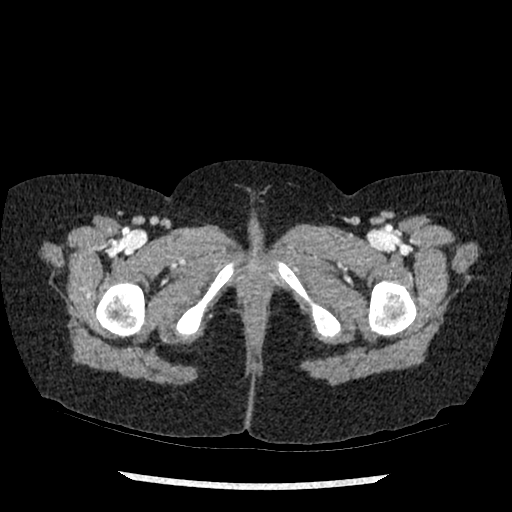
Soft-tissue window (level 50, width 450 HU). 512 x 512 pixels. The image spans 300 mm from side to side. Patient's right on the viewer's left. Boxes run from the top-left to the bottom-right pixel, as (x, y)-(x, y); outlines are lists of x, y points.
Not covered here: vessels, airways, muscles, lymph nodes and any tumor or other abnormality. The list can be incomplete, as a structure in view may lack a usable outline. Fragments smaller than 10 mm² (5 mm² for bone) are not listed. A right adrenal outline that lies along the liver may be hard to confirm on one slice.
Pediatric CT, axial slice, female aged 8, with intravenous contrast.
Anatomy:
- Right proximal femur: outline (117, 284) (136, 285) (141, 288) (143, 293) (144, 320) (140, 328) (131, 335) (120, 335) (115, 333) (102, 325) (96, 315) (98, 303) (106, 291) (111, 286); 7.0 cm²
- Left proximal femur: outline (380, 281) (397, 284) (404, 288) (415, 306) (415, 317) (411, 323) (402, 330) (391, 335) (380, 334) (374, 331) (370, 326) (369, 307) (372, 290) (374, 285); 7.0 cm²
- Other bones: outline (230, 263) (232, 264) (232, 274) (229, 279) (206, 304) (196, 331) (187, 335) (180, 333) (176, 328) (180, 318) (190, 308) (196, 305) (202, 299) (219, 272); outline (279, 262) (285, 264) (293, 272) (310, 301) (328, 311) (338, 321) (340, 329) (337, 333) (332, 336) (324, 336) (317, 330) (312, 315) (311, 304) (282, 278) (278, 270)
- Skin surface: outline (227, 160) (262, 160) (304, 166) (320, 172) (345, 190) (356, 190) (392, 176) (434, 170) (472, 170) (495, 178) (510, 214) (510, 298) (489, 358) (467, 397) (427, 421) (404, 429) (325, 445) (276, 445) (243, 434) (182, 439) (143, 433) (81, 415) (44, 395) (22, 358) (1, 297) (1, 213) (11, 191) (22, 182) (40, 176) (101, 174) (165, 192) (193, 171)